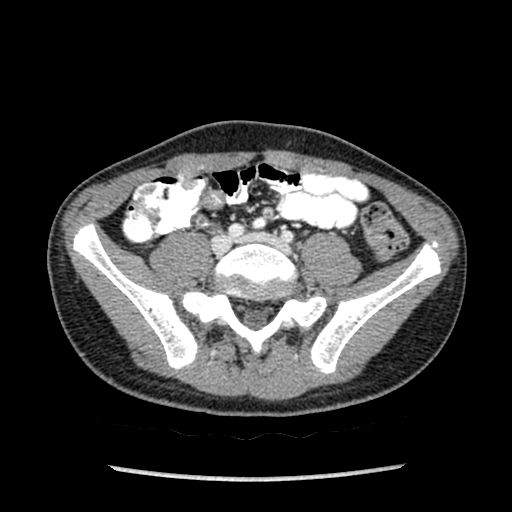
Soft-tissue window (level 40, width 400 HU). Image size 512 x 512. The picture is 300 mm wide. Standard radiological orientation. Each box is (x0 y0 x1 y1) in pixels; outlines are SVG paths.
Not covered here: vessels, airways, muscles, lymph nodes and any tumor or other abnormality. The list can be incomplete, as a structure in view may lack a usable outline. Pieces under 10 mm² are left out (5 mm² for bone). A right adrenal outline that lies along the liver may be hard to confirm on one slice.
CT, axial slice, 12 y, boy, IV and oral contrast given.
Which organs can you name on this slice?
Small intestine and large intestine.
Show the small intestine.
Outline M263 160L287 170L358 179L369 188L371 198L365 204L354 202L359 209L356 219L343 229L318 228L298 219H272L261 229L251 228L252 221L262 214L265 206L275 208L280 201L279 192L260 179L249 184L246 202L225 204L217 210L204 208L200 200L203 193L219 187L210 175L211 171L238 170Z.
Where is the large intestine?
Outline M196 173H202L207 177L199 198V203L209 220L206 229H175L144 245L130 243L122 237V217L137 186L160 175L181 176Z; (359 201 409 262).
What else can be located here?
- Bones: outline M90 224L93 225L110 261L125 277L139 286L164 294L171 300L176 315L192 335L197 346L191 362L179 368L172 367L159 336L134 303L104 273L73 248L76 234L81 228Z; outline M189 292H199L208 297L219 294L224 295L238 321L253 331L260 330L269 324L289 300L306 302L319 296L324 298L326 305L321 314L308 326L299 324L293 318L290 319L291 323L282 321L278 328L261 343L260 349L256 351L245 337L237 333L220 317L204 322L198 314L189 311L183 304L184 295Z; (216 244 294 284); outline M426 244L437 254L440 271L418 282L370 316L345 343L337 357L335 369L328 373L321 371L312 361L311 350L340 303L368 295L389 285L409 267Z
- Skin surface: outline M225 120L297 125L333 134L422 183L453 211L463 230L467 250L461 308L443 347L407 383L381 397L320 413L290 417H230L176 409L130 396L100 379L75 352L54 307L46 264L50 228L59 207L80 183L99 170L191 128Z